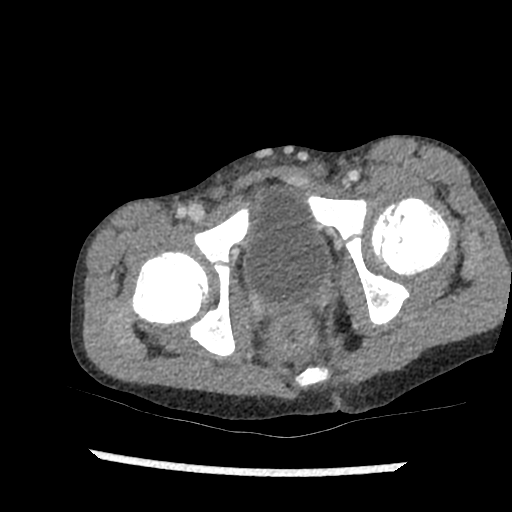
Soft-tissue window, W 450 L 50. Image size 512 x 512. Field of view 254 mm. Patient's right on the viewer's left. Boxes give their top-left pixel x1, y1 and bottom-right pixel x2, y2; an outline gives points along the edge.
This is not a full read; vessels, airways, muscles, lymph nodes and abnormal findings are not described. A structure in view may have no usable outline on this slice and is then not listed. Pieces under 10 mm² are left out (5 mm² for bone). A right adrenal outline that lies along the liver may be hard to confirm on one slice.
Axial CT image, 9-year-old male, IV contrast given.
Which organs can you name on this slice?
Bladder, rectum, upper right femur and upper left femur.
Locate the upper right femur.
Outline [168, 251, 181, 252, 191, 257, 202, 268, 207, 280, 207, 296, 197, 313, 185, 321, 173, 324, 148, 321, 136, 314, 132, 308, 133, 291, 142, 265, 148, 259]; area 10.9 cm².
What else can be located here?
Bladder: outline [273, 187, 292, 188, 304, 196, 331, 259, 331, 274, 325, 291, 308, 303, 279, 311, 267, 311, 260, 306, 248, 285, 243, 263, 255, 194]; area 20.7 cm²
Rectum: outline [306, 307, 311, 309, 319, 326, 317, 352, 312, 360, 303, 367, 280, 368, 270, 360, 266, 353, 264, 343, 266, 327, 274, 316]; area 6.9 cm²
Upper left femur: outline [405, 198, 419, 198, 426, 202, 443, 218, 449, 230, 449, 242, 442, 257, 428, 269, 410, 275, 400, 275, 387, 266, 375, 253, 371, 242, 372, 230, 378, 216, 390, 204]; area 11.4 cm²
Remaining bones: outline [242, 209, 246, 209, 248, 214, 246, 233, 229, 248, 226, 262, 220, 260, 216, 262, 229, 268, 228, 310, 234, 340, 234, 350, 228, 355, 220, 356, 206, 349, 190, 335, 191, 326, 209, 311, 216, 309, 220, 301, 219, 276, 214, 267, 217, 263, 206, 257, 194, 238, 196, 234, 219, 225]; x1=297 y1=368 x2=327 y2=385; x1=308 y1=196 x2=366 y2=239; outline [355, 237, 361, 239, 360, 247, 362, 259, 367, 270, 376, 276, 381, 276, 400, 284, 409, 294, 402, 302, 398, 312, 385, 323, 375, 324, 370, 319, 363, 286, 354, 261, 346, 247, 346, 244]
Body surface (skin): outline [396, 135, 430, 138, 458, 151, 475, 168, 510, 226, 510, 302, 497, 337, 486, 352, 376, 409, 251, 421, 219, 419, 169, 409, 111, 389, 95, 380, 81, 366, 70, 334, 74, 271, 84, 242, 111, 212, 134, 200, 189, 188, 234, 160, 266, 148, 301, 146, 336, 151]